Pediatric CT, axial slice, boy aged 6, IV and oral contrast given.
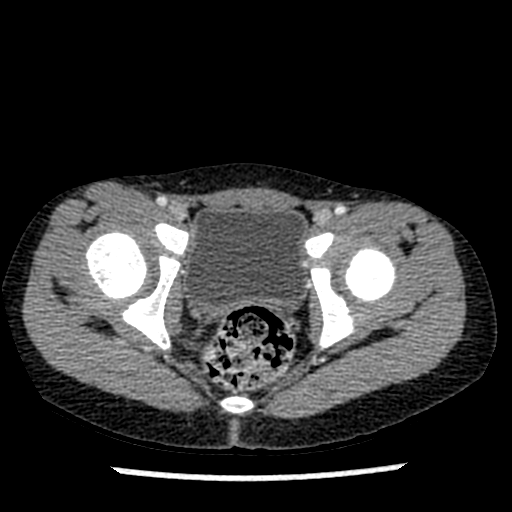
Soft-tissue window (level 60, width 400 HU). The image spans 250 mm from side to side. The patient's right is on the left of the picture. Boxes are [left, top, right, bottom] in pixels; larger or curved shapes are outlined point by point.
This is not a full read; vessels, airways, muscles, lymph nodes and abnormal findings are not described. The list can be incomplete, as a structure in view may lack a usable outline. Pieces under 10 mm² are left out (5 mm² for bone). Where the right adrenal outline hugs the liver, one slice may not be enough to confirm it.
Structures:
Urinary bladder: outline 229,210 279,211 303,219 305,235 301,257 305,285 291,311 250,297 213,315 201,317 196,312 187,284 196,218 202,211. Rectum: outline 253,305 280,311 289,322 297,341 297,358 293,368 282,380 262,388 229,390 218,387 202,373 200,344 224,314. Right proximal femur at outline 107,232 128,236 136,246 143,261 143,277 139,286 133,293 122,297 113,297 98,291 87,276 86,248 95,237. Left proximal femur at [347, 251, 392, 298]. The other bones are at outline 163,255 173,258 179,263 179,267 165,299 163,310 164,327 169,339 169,347 165,349 125,321 122,315 130,305 139,299 146,298 155,290 160,280 159,257; [155, 223, 188, 254]; [221, 396, 252, 412]; [305, 232, 333, 258]; outline 313,267 329,270 329,285 332,291 345,302 345,305 349,310 347,314 352,320 352,331 348,335 326,347 322,347 320,344 324,323 321,305 312,281 311,269. The outer skin contour is at outline 235,162 282,166 345,184 390,192 414,202 455,227 477,255 495,307 495,342 479,376 442,403 379,431 328,445 281,451 187,449 140,441 96,427 48,401 24,363 1,300 1,276 31,219 52,198 85,183.